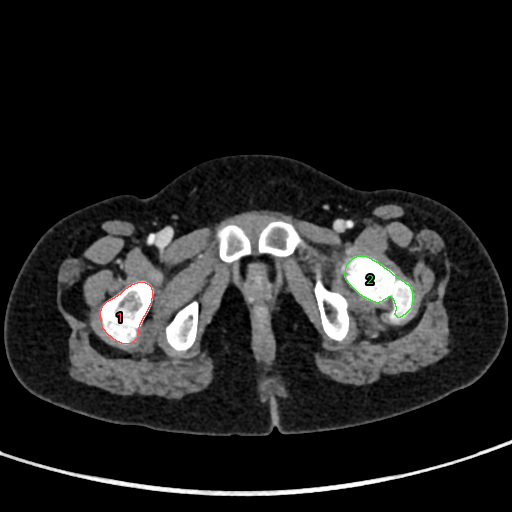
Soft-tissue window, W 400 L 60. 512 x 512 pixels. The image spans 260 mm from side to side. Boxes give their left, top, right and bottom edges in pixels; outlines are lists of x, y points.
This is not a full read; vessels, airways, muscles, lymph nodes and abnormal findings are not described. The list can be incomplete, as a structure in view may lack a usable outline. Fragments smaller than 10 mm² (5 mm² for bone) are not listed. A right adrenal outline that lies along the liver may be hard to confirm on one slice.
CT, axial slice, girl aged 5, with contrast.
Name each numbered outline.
1: upper right femur
2: upper left femur
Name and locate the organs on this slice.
- Upper right femur: left=100, top=282, right=152, bottom=343
- Upper left femur: outline (356, 256) (367, 256) (371, 258) (410, 286) (412, 290) (412, 305) (405, 314) (400, 317) (394, 314) (396, 307) (390, 296) (382, 301) (375, 302) (359, 294) (347, 282) (344, 277) (346, 264)
- Remaining bones: left=166, top=302, right=198, bottom=350; left=219, top=225, right=250, bottom=262; left=259, top=222, right=300, bottom=256; left=314, top=281, right=348, bottom=340; left=390, top=314, right=396, bottom=319
- Body surface (skin): outline (241, 154) (267, 154) (298, 160) (357, 188) (398, 189) (420, 194) (443, 204) (462, 218) (489, 254) (510, 301) (510, 333) (483, 376) (443, 399) (383, 421) (321, 433) (259, 437) (206, 437) (105, 425) (61, 411) (30, 393) (14, 375) (1, 347) (1, 316) (22, 265) (44, 233) (64, 217) (86, 206) (115, 196) (151, 194) (198, 164)